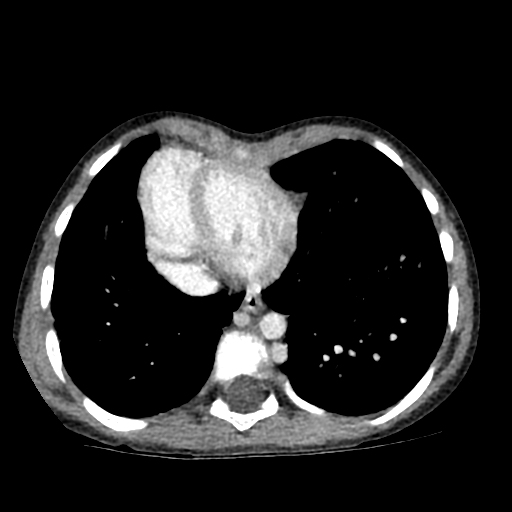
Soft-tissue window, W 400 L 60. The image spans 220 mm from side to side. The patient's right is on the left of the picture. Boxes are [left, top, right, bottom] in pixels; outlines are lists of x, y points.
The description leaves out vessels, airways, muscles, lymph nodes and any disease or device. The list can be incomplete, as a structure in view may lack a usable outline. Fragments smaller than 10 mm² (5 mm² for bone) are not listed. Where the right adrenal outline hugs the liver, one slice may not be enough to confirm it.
Axial CT, 7-year-old male, IV contrast given.
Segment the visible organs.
| Label | Position |
|---|---|
| Right lung | outline 145,136 155,136 158,140 157,146 139,168 135,186 145,260 158,276 186,296 203,298 224,294 240,295 241,299 231,312 229,322 220,328 209,374 198,390 186,401 164,411 131,417 105,409 85,393 68,372 60,350 62,338 52,312 52,293 60,244 76,207 99,172 129,144 |
| Heart | outline 171,145 192,146 253,165 267,174 293,201 297,208 295,246 282,271 272,282 235,292 222,289 207,295 191,295 175,286 151,262 137,185 148,159 |
| Vertebral canal | [227, 378, 262, 411] |
| Esophagus | [241, 294, 263, 314] |
| Left lung | outline 333,140 367,144 402,170 429,213 447,276 445,329 423,374 390,405 353,415 329,411 307,401 295,391 282,367 288,360 286,333 290,315 273,309 264,296 265,290 280,279 296,253 298,219 309,193 282,184 274,178 271,169 282,160 |
| Bone | [40, 266, 53, 308]; [45, 330, 63, 380]; [55, 204, 72, 235]; outline 86,398 110,414 131,420 141,420 145,423 145,425 140,429 128,431 117,431 112,429 96,419 86,409 83,404; outline 118,144 119,146 117,151 96,173 91,175 89,173 89,170 93,163 102,154; outline 271,395 273,395 277,402 276,411 271,415 257,420 248,428 243,430 239,430 229,421 220,418 210,412 212,404 219,399 227,406 227,408 231,412 240,414 253,413 260,410 262,408 262,404; [216, 332, 267, 379]; outline 286,383 297,397 321,410 322,413 312,413 295,403 286,392; outline 431,368 433,368 431,379 426,388 415,401 398,414 382,423 370,423 371,421 384,415 395,407 414,388; outline 377,141 381,142 391,149 399,157 402,162 402,165 399,165 380,150 375,145; [422, 189, 438, 213]; [440, 231, 453, 261]; [448, 285, 458, 330] |
| Body surface (skin) | outline 162,111 193,114 245,131 266,130 315,117 354,118 383,130 419,160 443,189 463,224 473,253 479,287 480,313 475,350 462,379 441,403 409,426 350,449 223,459 157,457 110,446 76,432 56,414 30,375 14,332 16,302 28,257 50,205 85,154 126,122 |